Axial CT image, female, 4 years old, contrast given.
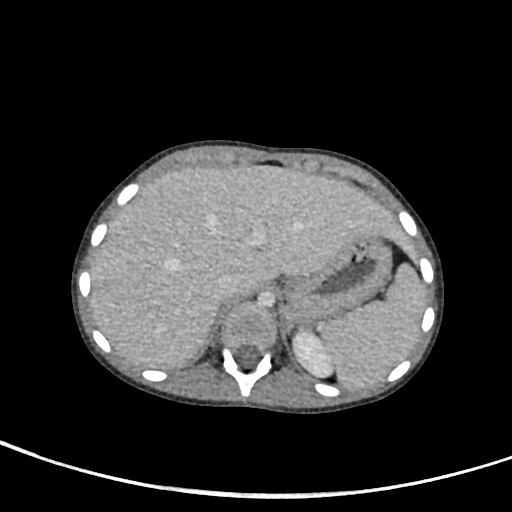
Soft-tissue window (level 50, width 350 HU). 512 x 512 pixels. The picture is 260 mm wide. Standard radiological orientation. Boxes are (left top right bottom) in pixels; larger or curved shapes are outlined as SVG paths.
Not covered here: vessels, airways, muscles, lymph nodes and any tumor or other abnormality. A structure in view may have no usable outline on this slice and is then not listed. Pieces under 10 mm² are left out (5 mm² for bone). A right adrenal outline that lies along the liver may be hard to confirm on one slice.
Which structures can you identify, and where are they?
Spinal canal: (234 346 258 368)
Liver: outline M262 164L340 180L373 197L397 218L411 238L417 265L389 237L371 233L355 235L309 273H279L253 291L226 283L218 285L214 290L217 306L211 329L199 350L184 366L151 368L121 357L97 325L91 303L92 263L108 233L110 221L144 184L172 168H234Z
Spleen: outline M404 263L417 274L425 295L417 340L402 360L375 382L359 388L347 387L338 380L334 361L322 339L323 330L330 322L350 311L383 299Z
Stomach: outline M363 235L377 236L390 248L391 269L382 288L371 298L332 317L303 327L298 325L288 312L278 276L311 274L321 268L348 240Z
Left adrenal gland: (286 318 294 334)
Left kidney: (292 329 333 377)
Bones: (79 272 90 295); (91 224 106 245); (93 331 109 351); (118 184 137 204); (143 370 165 381); outline M225 350H227L230 353L235 362L236 369L244 375L254 373L257 369L258 364L264 357L267 354L269 356L270 367L266 373L260 376L253 383L247 395L242 394L237 380L226 370L224 366Z; (316 384 338 396); (388 361 409 380); (399 212 416 235); (420 259 432 282); (422 308 434 330)
Skin surface: outline M201 140L318 148L345 154L376 169L409 202L426 226L439 256L443 276V311L428 356L400 388L371 403L325 413L193 405L142 391L115 376L93 356L80 334L72 305V270L84 230L105 197L140 164L172 146Z